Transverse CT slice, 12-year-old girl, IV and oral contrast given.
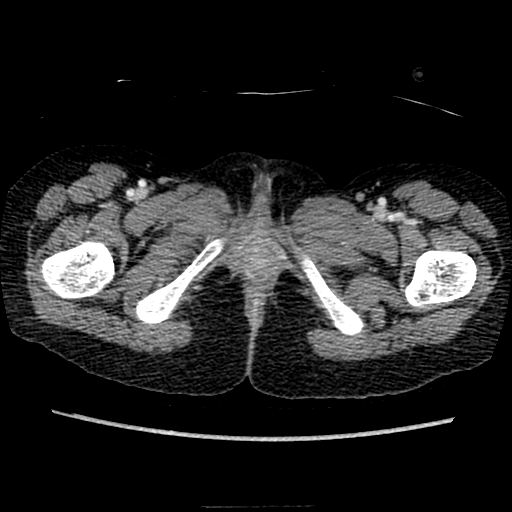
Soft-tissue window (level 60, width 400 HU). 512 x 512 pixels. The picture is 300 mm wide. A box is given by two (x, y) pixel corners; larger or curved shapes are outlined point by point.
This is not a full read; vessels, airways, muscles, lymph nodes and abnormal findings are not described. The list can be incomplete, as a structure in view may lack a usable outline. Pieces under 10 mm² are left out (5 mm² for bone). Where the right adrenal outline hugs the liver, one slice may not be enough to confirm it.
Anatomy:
The right proximal femur is at outline (88, 242) (100, 244) (108, 251) (113, 265) (112, 277) (99, 289) (88, 295) (82, 297) (58, 295) (44, 278) (43, 263) (55, 254); about 10.2 cm² on this slice. The rectum is at (242, 261)-(274, 295); about 3.1 cm² on this slice. Left proximal femur: outline (430, 250) (464, 254) (473, 261) (476, 273) (473, 285) (468, 293) (452, 300) (430, 304) (415, 305) (408, 301) (407, 288) (414, 276) (416, 262); about 10.2 cm² on this slice. Other bones at outline (215, 240) (219, 241) (221, 249) (188, 282) (167, 317) (156, 323) (148, 323) (140, 319) (136, 312) (138, 302) (171, 283) (194, 261) (208, 244); outline (307, 259) (312, 262) (325, 284) (333, 294) (358, 316) (362, 323) (362, 326) (358, 332) (354, 334) (344, 333) (334, 324) (335, 321) (328, 309) (324, 306) (324, 303) (305, 271) (306, 267) (304, 262). The outer skin contour is at outline (84, 144) (119, 144) (139, 148) (189, 168) (202, 166) (233, 152) (249, 152) (298, 162) (334, 186) (345, 184) (374, 168) (402, 162) (449, 164) (484, 178) (499, 191) (510, 211) (511, 239) (510, 299) (489, 356) (472, 369) (448, 375) (405, 395) (366, 399) (283, 399) (248, 385) (239, 385) (208, 397) (168, 395) (129, 387) (84, 371) (14, 331) (1, 299) (0, 272) (1, 211) (12, 187) (43, 158).